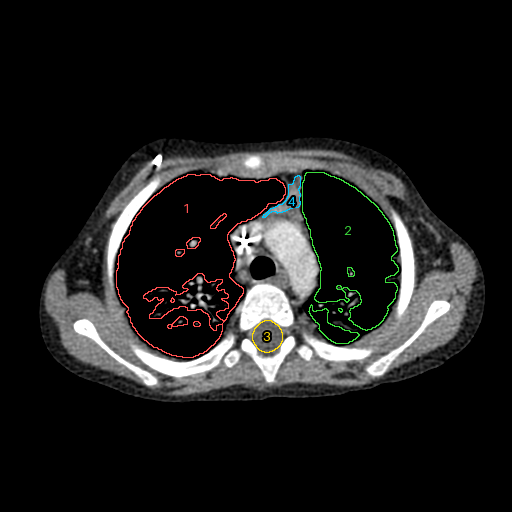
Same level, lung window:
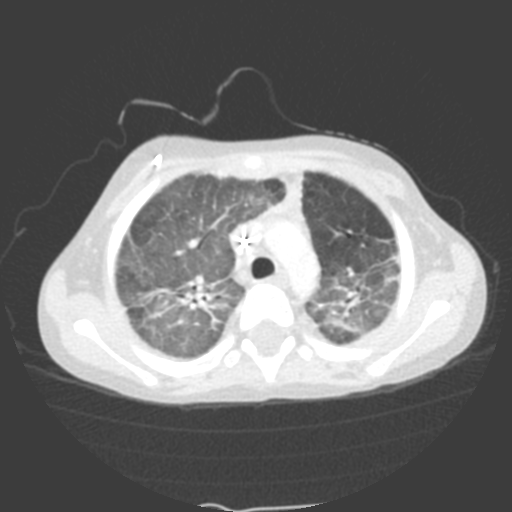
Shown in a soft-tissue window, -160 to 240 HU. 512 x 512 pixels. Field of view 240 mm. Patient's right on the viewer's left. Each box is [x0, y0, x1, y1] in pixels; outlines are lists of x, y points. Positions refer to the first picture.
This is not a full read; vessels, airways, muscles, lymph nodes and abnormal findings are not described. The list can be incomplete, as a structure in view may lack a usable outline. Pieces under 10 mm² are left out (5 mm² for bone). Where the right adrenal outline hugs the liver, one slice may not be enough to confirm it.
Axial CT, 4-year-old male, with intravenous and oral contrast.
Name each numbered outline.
1: right lung
2: left lung
3: spinal canal
4: thymus
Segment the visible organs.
Spinal canal: [252, 320, 282, 352]. The right lung is at outline 187,174 210,174 220,180 232,177 256,182 276,178 285,187 280,201 269,203 260,213 238,223 228,233 227,239 235,258 229,276 243,288 243,293 222,323 219,338 206,351 193,357 171,355 144,340 132,326 126,312 128,308 116,287 118,255 132,221 154,195 with a hole 198,273 207,282 221,279 216,289 223,289 228,295 221,299 228,307 216,312 223,322 215,330 209,324 208,314 201,309 188,310 179,306 160,318 149,317 163,299 154,297 149,301 143,297 146,293 157,287 167,287 180,294 188,289 182,286; 37.0 cm². The left lung is at outline 306,172 324,172 355,187 378,207 393,230 397,251 391,259 398,271 385,281 394,282 397,290 383,320 371,329 362,329 348,319 350,308 361,301 355,290 342,289 349,299 347,302 343,299 326,302 314,299 320,287 321,268 302,212 302,182; outline 311,304 312,309 314,311 321,310 324,308 328,310 327,321 329,323 335,326 339,326 345,330 349,330 351,332 357,332 359,335 348,343 335,343 331,341 319,330 319,325 310,315 308,311; 24.0 cm². Thymus: outline 297,175 300,176 300,186 298,189 300,193 299,206 277,213 275,211 272,211 265,217 262,217 263,214 270,208 278,204 281,204 286,199 288,195 288,184 291,184 293,182 294,177; 1.2 cm². Esophagus: [275, 271, 290, 287]. Bones at outline 82,319 88,320 93,325 101,341 110,350 129,364 150,374 155,379 156,382 153,384 145,383 136,372 118,361 92,338 78,333 74,329 74,324 78,320; outline 154,181 157,182 155,188 134,213 121,236 113,255 110,274 108,265 108,248 114,226 129,203 143,189; outline 232,338 231,345 223,353 214,366 201,372 178,377 154,369 144,362 135,351 136,349 141,350 153,356 173,362 191,362 209,353 225,340 229,340; [225, 351, 238, 366]; [241, 284, 292, 329]; outline 290,336 293,338 294,344 283,357 274,374 273,380 268,381 262,369 257,364 252,355 242,348 242,342 245,339 249,340 256,349 256,355 263,359 266,359 273,358 277,355 280,352 281,345 283,342; [246, 156, 261, 167]; [299, 347, 311, 359]; outline 303,329 306,331 305,332 307,334 311,334 311,336 318,342 322,342 337,348 367,351 368,350 369,353 359,359 327,359 322,357 317,352 316,349 309,342 309,338 302,331; outline 437,300 447,302 449,304 448,310 431,321 407,346 390,361 382,373 375,375 370,373 368,371 368,368 370,366 402,346 418,330 424,321 429,307 434,301; outline 395,217 400,221 405,229 410,242 413,257 412,292 409,301 401,314 398,313 398,305 400,300 402,283 402,260. Skin surface: outline 298,137 344,140 386,156 407,175 431,209 469,245 481,267 484,305 474,335 459,352 419,375 367,389 322,397 244,401 165,402 145,399 80,377 56,360 44,341 40,326 39,304 44,282 117,171 135,151 163,138 257,142.